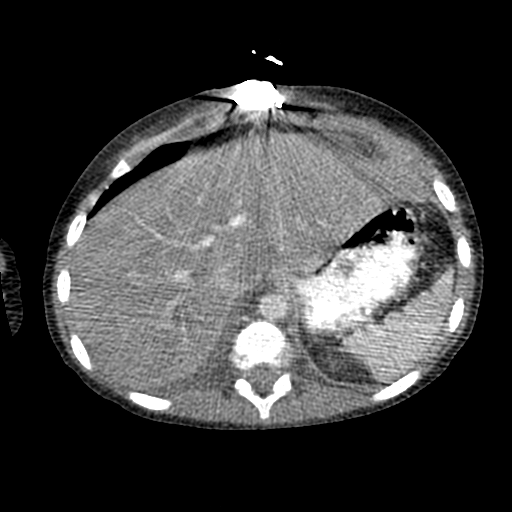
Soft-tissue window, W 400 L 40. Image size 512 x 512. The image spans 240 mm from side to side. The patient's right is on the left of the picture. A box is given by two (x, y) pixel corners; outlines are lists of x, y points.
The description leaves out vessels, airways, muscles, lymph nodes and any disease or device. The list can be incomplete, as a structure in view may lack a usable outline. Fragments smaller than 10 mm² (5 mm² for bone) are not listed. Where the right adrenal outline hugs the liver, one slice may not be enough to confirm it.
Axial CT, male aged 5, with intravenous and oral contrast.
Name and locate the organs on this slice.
The liver is at outline (282, 129) (309, 132) (384, 158) (419, 180) (428, 190) (428, 197) (422, 202) (405, 199) (383, 207) (304, 274) (291, 281) (262, 287) (234, 309) (205, 358) (178, 381) (161, 386) (141, 385) (109, 372) (92, 355) (80, 333) (73, 299) (76, 256) (95, 217) (144, 178) (200, 148) (257, 132). Right lung: outline (168, 144) (182, 144) (185, 147) (181, 154) (175, 159) (159, 167) (156, 167) (138, 177) (104, 202) (100, 203) (103, 195) (117, 180) (134, 170) (155, 150). The spinal canal is at (248, 364)-(275, 392). Stomach at outline (402, 202) (412, 204) (420, 211) (426, 233) (423, 262) (411, 286) (387, 307) (342, 333) (330, 337) (312, 334) (304, 325) (300, 312) (300, 282) (377, 213). Left kidney at (329, 354)-(344, 366). Spleen: outline (449, 264) (454, 267) (451, 295) (433, 343) (405, 373) (391, 379) (379, 378) (363, 359) (345, 348) (345, 341) (421, 294). Bones: (57, 270)-(70, 302); (67, 215)-(85, 245); (71, 335)-(90, 368); (112, 160)-(129, 177); (130, 392)-(169, 409); (235, 321)-(284, 369); outline (284, 374) (287, 374) (289, 376) (290, 388) (271, 404) (268, 410) (268, 415) (264, 418) (261, 417) (259, 409) (250, 400) (242, 395) (235, 386) (236, 382) (239, 379) (243, 379) (250, 385) (251, 391) (254, 395) (262, 399) (265, 399) (274, 392) (274, 384); outline (415, 371) (418, 373) (418, 376) (414, 382) (403, 391) (385, 399) (374, 398) (374, 396) (383, 389) (390, 386) (394, 382) (396, 382) (409, 373); (434, 180)-(455, 210); (449, 298)-(463, 331); (457, 237)-(470, 266). The skin surface is at (1, 243)-(20, 311); outline (251, 80) (335, 86) (391, 106) (433, 138) (455, 167) (467, 191) (483, 252) (481, 296) (473, 327) (456, 355) (433, 381) (390, 407) (341, 421) (277, 429) (207, 429) (155, 421) (136, 415) (92, 390) (65, 362) (50, 335) (41, 293) (48, 241) (66, 197) (91, 160) (122, 130) (151, 112) (203, 91).